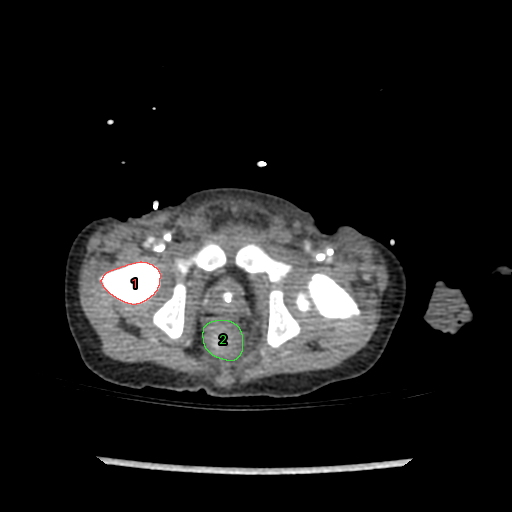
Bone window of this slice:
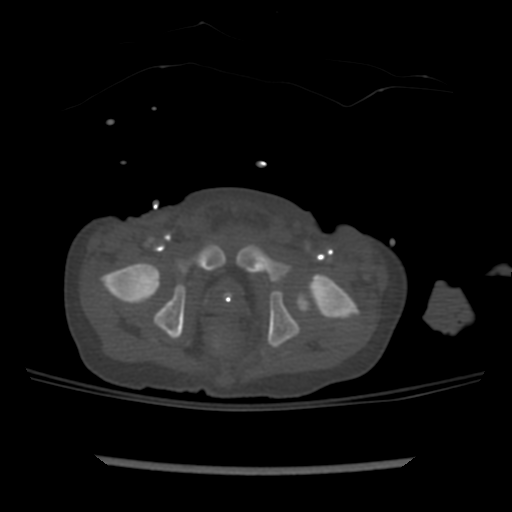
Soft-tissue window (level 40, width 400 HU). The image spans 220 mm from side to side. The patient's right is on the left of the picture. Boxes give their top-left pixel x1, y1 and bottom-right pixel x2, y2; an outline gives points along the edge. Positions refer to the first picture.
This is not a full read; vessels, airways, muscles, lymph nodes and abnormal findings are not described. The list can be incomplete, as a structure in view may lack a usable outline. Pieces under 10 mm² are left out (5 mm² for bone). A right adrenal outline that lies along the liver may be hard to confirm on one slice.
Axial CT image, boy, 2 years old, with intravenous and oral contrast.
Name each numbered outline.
1: right proximal femur
2: rectum
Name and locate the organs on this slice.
Right proximal femur: x1=100 y1=261 x2=160 y2=304
Rectum: x1=202 y1=320 x2=242 y2=360
Prostate: x1=202 y1=275 x2=246 y2=315
Left proximal femur: x1=296 y1=273 x2=360 y2=318
Other bones: x1=153 y1=284 x2=185 y2=338; x1=193 y1=244 x2=225 y2=270; outline [248, 245, 253, 245, 257, 247, 272, 260, 289, 266, 289, 269, 284, 275, 276, 281, 270, 280, 268, 273, 265, 271, 253, 273, 248, 271, 236, 262, 236, 256, 238, 252]; x1=267 y1=290 x2=299 y2=347
Skin surface: outline [214, 188, 243, 188, 271, 194, 296, 205, 325, 234, 341, 228, 355, 230, 380, 242, 395, 255, 405, 277, 405, 303, 385, 348, 366, 371, 352, 379, 335, 381, 297, 396, 218, 397, 203, 389, 175, 391, 151, 386, 127, 387, 107, 381, 88, 368, 70, 330, 64, 301, 66, 264, 78, 235, 98, 220, 134, 216]